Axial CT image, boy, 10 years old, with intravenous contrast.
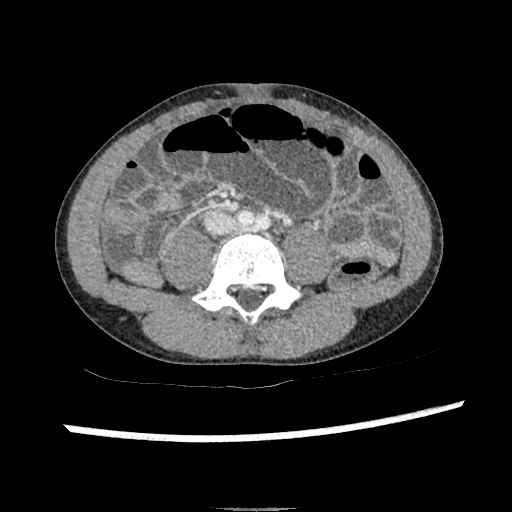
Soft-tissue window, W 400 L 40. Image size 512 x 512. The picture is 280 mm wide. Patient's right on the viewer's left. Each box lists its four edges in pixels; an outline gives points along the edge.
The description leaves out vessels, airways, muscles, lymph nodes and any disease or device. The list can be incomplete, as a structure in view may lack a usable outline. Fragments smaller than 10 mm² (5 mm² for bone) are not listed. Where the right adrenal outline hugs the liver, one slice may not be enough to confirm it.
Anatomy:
[{"structure": "small intestine", "location": ["outline (231, 103) (266, 103) (288, 110) (302, 120) (309, 146) (333, 160) (346, 154) (348, 142) (370, 155) (389, 183) (401, 219) (402, 247) (395, 266) (383, 269) (367, 256) (335, 262) (320, 218) (296, 222) (282, 210) (250, 211) (240, 204) (245, 194) (239, 192) (232, 181) (221, 179) (215, 188) (190, 200) (189, 211) (162, 238) (156, 259) (133, 257) (123, 264) (120, 273) (113, 272) (104, 259) (100, 221) (124, 165) (158, 128)"]},
{"structure": "large intestine", "location": ["left=122, top=258, right=163, bottom=289", "outline (308, 124) (313, 124) (328, 134) (340, 136) (343, 140) (345, 148) (343, 155) (341, 157) (334, 158) (326, 151) (313, 147) (310, 144) (305, 131) (305, 126)", "left=328, top=258, right=380, bottom=290"]},
{"structure": "bones", "location": ["outline (245, 234) (259, 236) (273, 244) (280, 255) (286, 283) (299, 293) (286, 309) (268, 307) (253, 323) (248, 315) (244, 317) (231, 306) (209, 310) (193, 299) (209, 286) (222, 247) (233, 238) with a hole (236, 283) (251, 287) (256, 283) (272, 283) (275, 291) (255, 311) (247, 313) (226, 293) (225, 289)"]},
{"structure": "skin surface", "location": ["outline (222, 83) (290, 84) (336, 98) (375, 123) (416, 168) (439, 214) (441, 260) (426, 297) (394, 331) (347, 355) (307, 365) (184, 365) (154, 359) (127, 347) (98, 327) (76, 304) (62, 280) (55, 251) (56, 221) (72, 182) (113, 134) (146, 110) (185, 90)"]}]